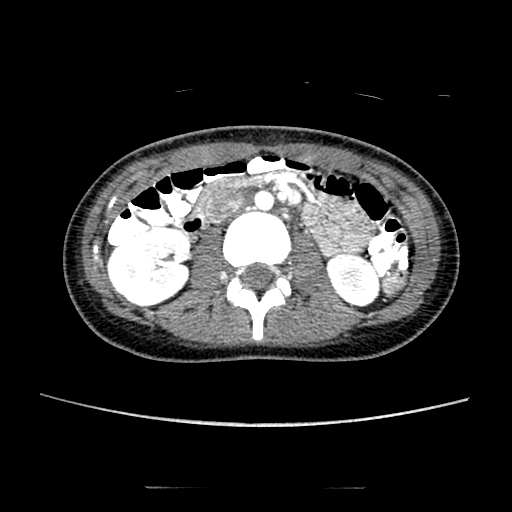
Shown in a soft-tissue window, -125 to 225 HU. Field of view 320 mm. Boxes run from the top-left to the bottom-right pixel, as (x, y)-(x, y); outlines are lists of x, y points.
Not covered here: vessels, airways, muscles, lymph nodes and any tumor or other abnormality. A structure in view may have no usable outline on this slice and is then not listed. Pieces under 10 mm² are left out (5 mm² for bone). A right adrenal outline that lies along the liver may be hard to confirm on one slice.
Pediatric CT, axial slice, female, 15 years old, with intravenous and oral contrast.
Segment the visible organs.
The duodenum is at outline (254, 175) (261, 177) (263, 182) (260, 184) (248, 186) (221, 187) (216, 189) (209, 196) (205, 204) (205, 213) (208, 226) (194, 241) (191, 239) (188, 233) (180, 227) (180, 221) (189, 217) (192, 213) (200, 193) (205, 185) (226, 177) (242, 177). Small intestine at outline (315, 172) (339, 174) (351, 183) (355, 202) (374, 227) (373, 235) (359, 254) (337, 252) (324, 255) (312, 237) (304, 218) (304, 209) (309, 202) (316, 199) (316, 194) (301, 174). Large intestine at outline (262, 155) (296, 160) (312, 168) (305, 172) (274, 168) (211, 178) (201, 185) (188, 211) (173, 222) (141, 229) (114, 245) (108, 243) (107, 232) (115, 215) (133, 195) (159, 174); outline (357, 180) (373, 184) (401, 217) (408, 231) (409, 279) (402, 292) (394, 297) (389, 297) (384, 293) (380, 276) (370, 258) (369, 247) (377, 233) (377, 227) (356, 199) (355, 182). Right kidney at outline (158, 227) (179, 230) (187, 236) (190, 248) (186, 255) (169, 254) (163, 259) (184, 264) (188, 269) (188, 276) (183, 285) (166, 299) (141, 306) (130, 301) (114, 287) (108, 275) (107, 263) (113, 251) (126, 240) (135, 234). Left kidney: (328, 255)-(379, 305). Skeleton: outline (248, 212) (263, 212) (277, 219) (285, 228) (290, 247) (288, 253) (280, 262) (269, 265) (256, 261) (247, 265) (234, 266) (225, 258) (223, 247) (228, 228) (236, 218); outline (234, 278) (236, 278) (245, 289) (250, 290) (258, 300) (260, 300) (267, 291) (276, 285) (279, 278) (286, 279) (289, 284) (290, 292) (285, 296) (284, 302) (280, 305) (272, 306) (266, 312) (263, 318) (262, 336) (260, 339) (255, 339) (252, 335) (253, 322) (249, 311) (243, 307) (235, 305) (227, 296) (228, 285). The outer skin contour is at outline (246, 124) (313, 128) (373, 144) (406, 162) (435, 190) (445, 204) (457, 234) (457, 280) (440, 313) (411, 341) (390, 353) (361, 361) (244, 359) (164, 363) (115, 347) (98, 336) (82, 319) (66, 287) (62, 253) (72, 214) (91, 185) (117, 160) (146, 144) (195, 130).